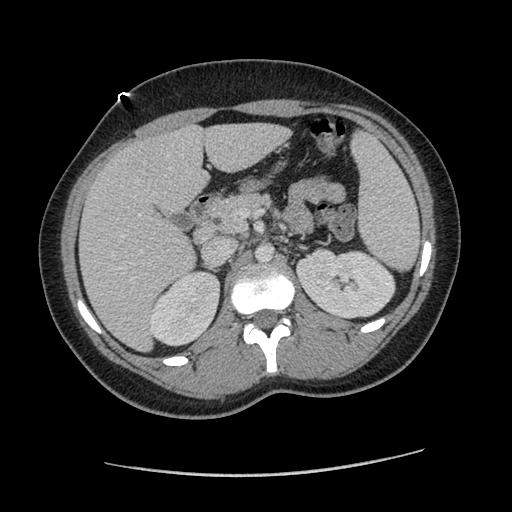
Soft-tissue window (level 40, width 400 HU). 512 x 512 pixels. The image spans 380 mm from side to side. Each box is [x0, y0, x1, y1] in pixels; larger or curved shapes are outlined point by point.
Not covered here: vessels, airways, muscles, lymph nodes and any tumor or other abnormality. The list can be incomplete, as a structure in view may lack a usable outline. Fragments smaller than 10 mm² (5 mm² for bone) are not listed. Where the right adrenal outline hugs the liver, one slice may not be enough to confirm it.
CT, axial slice, male, 16 years old, with intravenous contrast.
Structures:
Liver at outline 191,124 272,124 292,132 256,162 241,169 226,171 203,155 200,167 209,175 207,182 183,208 168,217 169,222 190,241 195,262 190,270 166,285 156,296 149,318 152,344 148,350 141,351 110,332 90,300 80,264 82,212 95,178 118,151 145,138. The right kidney is at outline 193,272 208,272 216,277 219,289 215,311 203,331 192,340 177,345 166,343 152,333 153,309 158,300 176,281. Gallbladder: [170, 211, 192, 228]. Duodenum at outline 209,193 213,194 216,197 215,201 203,212 202,218 200,220 197,219 192,211 192,204 200,196; [285, 204, 313, 232]. The pancreas is at outline 249,193 266,194 269,197 269,200 255,209 244,211 230,217 223,224 222,228 216,235 200,245 196,243 194,239 194,233 206,223 211,212 217,205 229,198. The spinal canal is at [255, 310, 276, 328]. Small intestine at [287, 178, 343, 203]. Left kidney at outline 317,249 327,250 335,255 360,252 371,256 392,276 393,292 380,309 370,315 348,318 325,310 303,288 296,273 297,262 309,257. Large intestine at [309, 115, 345, 157]; [315, 201, 355, 242]. The spleen is at outline 356,131 367,132 378,140 402,172 412,192 418,214 419,244 413,264 407,271 394,269 382,262 360,234 360,173 351,152 351,141. Bones at outline 79,302 85,306 99,327 98,331 91,327 80,313 78,308; [164, 356, 186, 365]; [232, 276, 293, 313]; outline 285,320 287,320 288,322 286,326 289,330 289,333 287,335 282,336 278,340 275,349 275,370 269,371 267,368 265,354 257,343 248,343 244,339 244,329 248,325 251,325 268,337 272,331 280,324 283,324; [362, 320, 383, 331]; outline 426,243 430,245 431,252 427,266 425,270 421,273 420,267 422,261 422,252 424,245. Skin surface: outline 245,58 300,62 331,70 373,92 409,119 436,150 453,186 461,234 457,268 441,315 426,343 407,366 377,385 333,397 275,393 238,412 210,419 158,415 135,407 110,392 81,363 60,334 42,285 38,259 40,227 48,201 61,176 102,117 123,95 140,83 176,68.